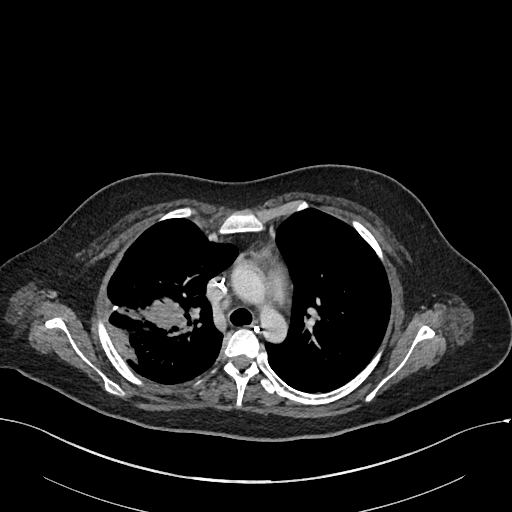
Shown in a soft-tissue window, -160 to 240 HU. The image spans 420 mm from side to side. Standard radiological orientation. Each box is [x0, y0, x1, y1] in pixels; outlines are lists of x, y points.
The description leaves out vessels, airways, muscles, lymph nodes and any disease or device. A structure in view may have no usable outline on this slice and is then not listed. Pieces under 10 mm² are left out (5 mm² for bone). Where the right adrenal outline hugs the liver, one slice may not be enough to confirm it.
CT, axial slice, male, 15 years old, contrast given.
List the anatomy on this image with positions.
| Label | Position |
|---|---|
| Spinal canal | [234, 355, 248, 368] |
| Right lung | outline 173,218 192,222 209,242 229,244 237,253 205,284 204,295 211,307 211,321 222,336 215,360 190,379 162,383 135,369 140,362 130,344 130,335 136,330 115,325 111,316 117,313 140,322 141,329 147,332 152,330 145,324 151,323 163,330 168,338 186,335 189,341 193,330 202,325 199,321 202,309 198,305 186,309 168,295 155,297 142,307 118,305 108,296 108,285 124,255 139,237 151,226 with a hole 195,273 199,275 183,287 181,284 185,277 |
| Left lung | outline 307,208 340,220 369,245 383,267 391,296 385,332 371,358 349,380 327,391 302,391 289,385 270,366 266,350 267,344 278,345 286,339 294,296 294,284 276,243 276,233 285,220 with a hole 316,296 322,303 319,306 315,305 with a hole 310,305 318,310 321,317 314,327 319,348 308,342 310,334 303,329 303,315 |
| Esophagus | [248, 321, 262, 334] |
| Skeleton | outline 56,317 64,323 70,338 82,355 111,382 116,384 121,390 126,392 126,394 123,397 116,395 106,389 105,382 101,375 77,353 68,335 60,327 46,327 45,323 48,320; outline 100,324 105,329 118,355 129,371 140,383 135,383 124,377 111,362 100,340; outline 184,209 188,209 190,211 188,215 166,217 162,219 166,214 170,212; [220, 215, 261, 233]; outline 229,362 237,370 236,373 240,377 245,377 247,375 246,370 250,367 253,362 255,362 258,370 247,380 241,397 241,402 239,404 237,403 238,389 236,381 224,369 225,365; outline 239,330 252,333 259,345 257,352 259,354 263,352 266,355 269,367 283,382 294,390 307,394 327,394 341,388 359,375 378,354 379,357 366,377 348,393 325,403 303,403 282,396 275,390 269,392 261,382 262,380 266,380 270,384 272,382 258,364 256,356 249,357 244,353 231,356 226,354 225,350 230,338; [298, 203, 306, 209]; outline 354,222 357,222 363,226 373,236 379,246 381,256 359,233 354,226; outline 423,325 429,327 434,332 434,335 430,338 425,338 418,341 411,349 403,365 377,389 370,399 366,399 367,396 404,360 412,347 413,341 419,329 |
| Outer skin contour | outline 319,164 366,168 396,180 421,201 449,243 491,281 511,312 510,353 492,371 384,423 315,439 248,441 219,435 156,431 105,417 13,369 0,366 0,265 49,236 101,188 123,178 149,172 171,172 240,183 |